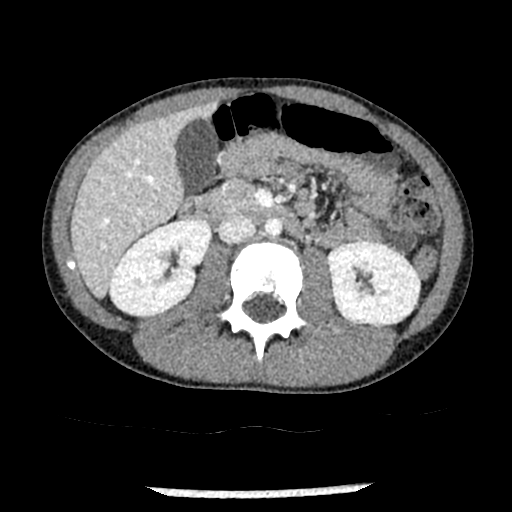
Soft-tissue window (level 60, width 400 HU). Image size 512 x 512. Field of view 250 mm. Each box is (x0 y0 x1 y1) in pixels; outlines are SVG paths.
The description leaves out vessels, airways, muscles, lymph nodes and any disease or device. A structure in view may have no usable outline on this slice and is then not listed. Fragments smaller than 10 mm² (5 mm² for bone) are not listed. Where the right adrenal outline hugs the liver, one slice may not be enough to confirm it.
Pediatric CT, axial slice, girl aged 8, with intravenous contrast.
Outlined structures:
Liver: outline M210 103L217 104L214 111L187 121L173 143L175 168L182 187L177 211L139 235L123 250L110 272L104 296L96 297L82 277L70 233L86 172L106 147L124 132L157 118Z. Right kidney: outline M198 219L208 224L210 240L201 262L191 267L195 278L188 294L169 309L152 316L139 317L120 310L110 298V283L117 264L128 249L164 225Z. Gallbladder: outline M202 118L211 124L215 133L216 170L212 181L207 187L196 193L189 194L178 171L175 146L183 128L189 122Z. Duodenum at outline M192 196L202 197L209 205L221 212V220L214 229L210 227L209 223L205 219H183L179 217L178 212L183 205L185 199Z; outline M277 206L287 207L294 213L302 230L301 237H297L289 233L284 227L283 221L279 217H268L263 222L261 227H258L247 217V214L254 208L262 207L269 209Z. Pancreas: outline M228 179H238L254 183L255 188L252 192V195L257 205L249 209L244 214L224 216V212L211 204L203 195L206 192L218 187Z. The large bowel is at outline M253 92H265L273 100V107L261 132L248 137L238 136L232 141L221 143L211 121L212 115L223 101L228 102L244 94Z; outline M416 174L425 175L437 195L440 208V228L433 234L420 230L394 231L389 228L387 223L390 204L399 183Z; outline M423 243L429 244L435 249L437 253V263L435 270L426 280H424L418 273L412 261Z. Small bowel at outline M290 102L369 120L397 145L400 170L385 221L391 232L410 233L418 238L409 253L405 254L387 243L363 239L325 248L305 232L303 218L313 220L317 228L324 231L344 215L348 195L346 177L320 163L306 164V176L302 181L280 174L252 180L217 176L226 147L258 136L264 131L274 109Z; (294 188 315 216). The vertebral canal is at outline M259 294H266L271 296L280 304L282 308V313L279 317L265 324H259L255 322L243 310L245 304L254 296Z. Left kidney at outline M354 242H376L388 246L402 254L416 271L420 280L419 300L415 309L403 320L371 326L351 322L339 312L332 291L328 254L336 246Z. The bone is at outline M263 242L288 248L299 261L301 288L295 308L303 323L294 327L287 336L279 333L270 335L265 341L263 354L258 357L252 335L243 329L233 330L231 324L222 316L232 304L234 294L230 276L240 262L245 248Z with a hole M257 291L272 292L285 303L286 312L265 324L255 322L243 312L241 305Z. The body surface (skin) is at outline M214 78H299L337 86L405 122L444 160L469 212L473 239L471 272L454 317L435 342L414 360L378 381L335 393H272L184 387L142 375L116 362L92 344L60 309L44 269L42 225L50 188L62 162L88 132L131 104L173 86Z.